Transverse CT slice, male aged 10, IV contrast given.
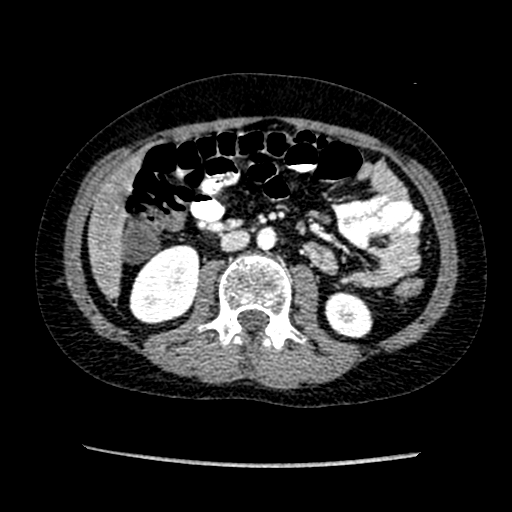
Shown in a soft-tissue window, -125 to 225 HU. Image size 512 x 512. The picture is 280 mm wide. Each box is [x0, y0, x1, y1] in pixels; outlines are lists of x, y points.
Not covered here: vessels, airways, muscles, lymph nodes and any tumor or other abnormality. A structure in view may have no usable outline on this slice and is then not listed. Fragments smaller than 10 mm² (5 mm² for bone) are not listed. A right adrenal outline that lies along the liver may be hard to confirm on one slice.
Outlined structures:
[{"structure": "liver", "location": ["outline 138,156 140,156 140,161 127,191 121,224 119,286 116,294 107,298 96,281 90,260 88,245 90,219 96,199 106,183 124,165"]},
{"structure": "small intestine", "location": ["outline 261,152 275,160 289,186 291,196 285,200 270,200 244,174 237,183 225,188 221,195 227,205 223,217 243,218 242,223 225,231 203,230 197,227 190,205 202,180 206,161 215,156 226,156 238,161", "outline 333,141 344,141 358,147 366,161 383,161 404,183 412,204 421,213 418,249 421,265 417,271 400,278 393,285 361,288 340,280 348,273 375,265 369,248 360,249 344,238 331,209 332,204 363,197 365,194 361,187 349,182 331,186 313,183 284,163 286,152 294,144 307,142 319,151", "outline 310,241 322,244 328,247 333,252 338,266 336,273 333,275 326,274 317,269 312,264 303,249 304,244"]},
{"structure": "large intestine", "location": ["outline 297,128 312,130 331,139 319,147 310,141 298,141 287,149 281,159 264,150 239,157 225,153 210,155 204,160 203,172 193,189 182,228 165,229 158,249 147,259 133,264 124,260 123,236 130,193 144,156 151,147 221,130 258,129 290,133", "outline 409,277 420,278 423,280 423,285 420,292 415,298 408,302 399,302 395,298 394,292 398,285 403,280"]},
{"structure": "right kidney", "location": ["outline 177,245 190,246 198,257 198,280 193,299 183,312 174,317 154,323 141,321 130,309 130,295 136,277 156,254"]},
{"structure": "left kidney", "location": ["outline 335,293 348,293 354,295 367,306 371,317 371,326 366,334 361,337 349,337 338,333 332,328 325,314 325,305 329,297"]},
{"structure": "bones", "location": ["outline 254,255 276,262 290,280 287,317 290,325 306,336 307,340 303,345 287,337 279,349 276,348 265,332 270,317 257,308 248,308 238,313 236,319 241,329 226,344 215,328 203,331 198,329 200,324 213,321 220,313 220,280 226,270 241,256"]},
{"structure": "skin surface", "location": ["outline 238,72 305,76 368,94 421,127 457,171 473,201 483,233 487,264 485,303 479,328 470,346 457,363 434,382 392,399 321,408 280,407 245,399 174,399 130,391 100,381 73,363 52,338 38,304 34,258 42,212 61,172 97,132 138,104 192,80"]}]